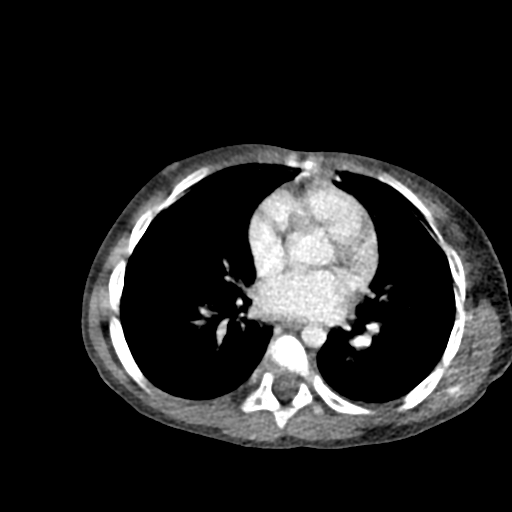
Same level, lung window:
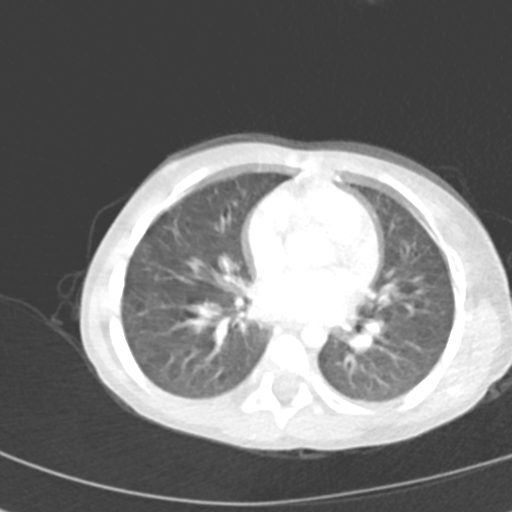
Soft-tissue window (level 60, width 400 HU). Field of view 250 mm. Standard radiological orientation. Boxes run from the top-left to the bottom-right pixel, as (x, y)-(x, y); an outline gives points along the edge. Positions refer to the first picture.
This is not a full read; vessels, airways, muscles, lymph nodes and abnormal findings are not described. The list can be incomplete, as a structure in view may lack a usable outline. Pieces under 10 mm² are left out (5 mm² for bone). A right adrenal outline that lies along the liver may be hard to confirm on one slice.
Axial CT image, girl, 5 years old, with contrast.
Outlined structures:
[{"structure": "spinal canal", "location": ["(273, 376)-(296, 399)"]},
{"structure": "right lung", "location": ["outline (246, 168) (256, 172) (284, 172) (290, 178) (257, 203) (243, 226) (241, 245) (251, 280) (245, 281) (236, 276) (236, 265) (225, 255) (219, 259) (224, 273) (217, 281) (235, 295) (235, 313) (221, 314) (215, 303) (205, 301) (193, 306) (198, 316) (186, 323) (198, 332) (211, 320) (215, 321) (215, 347) (211, 356) (220, 350) (230, 324) (237, 324) (245, 332) (249, 324) (255, 323) (267, 330) (267, 343) (251, 372) (232, 389) (212, 397) (175, 395) (144, 374) (126, 340) (122, 324) (122, 293) (128, 262) (148, 227) (165, 210) (201, 182)"], "area": "53.3 cm²"},
{"structure": "left lung", "location": ["outline (366, 180) (373, 181) (377, 188) (383, 185) (397, 195) (439, 247) (447, 262) (453, 293) (453, 322) (439, 358) (418, 383) (383, 401) (353, 399) (341, 393) (324, 378) (318, 366) (318, 353) (331, 334) (345, 341) (354, 354) (370, 348) (374, 339) (380, 336) (384, 323) (380, 319) (369, 319) (356, 332) (354, 325) (360, 318) (359, 308) (365, 304) (371, 306) (371, 300) (385, 306) (395, 289) (393, 283) (386, 283) (378, 290) (373, 286) (382, 257) (376, 214) (346, 185) with a hole (348, 353) (356, 360) (353, 368) (350, 362) (343, 363)"], "area": "36.7 cm²"},
{"structure": "heart", "location": ["outline (306, 177) (327, 182) (359, 202) (369, 215) (377, 245) (375, 270) (361, 297) (345, 312) (327, 318) (296, 317) (273, 308) (263, 295) (250, 246) (250, 225) (259, 205) (281, 185)"], "area": "34.2 cm²"},
{"structure": "esophagus", "location": ["(282, 317)-(302, 329)"]},
{"structure": "right nipple region", "location": ["(161, 162)-(178, 174)"]},
{"structure": "bones", "location": ["(109, 261)-(124, 304)", "outline (113, 318) (115, 318) (119, 322) (123, 337) (131, 357) (142, 376) (140, 381) (143, 385) (142, 386) (128, 373) (115, 350) (110, 334) (110, 326)", "outline (149, 210) (151, 211) (151, 218) (149, 223) (131, 251) (128, 252) (126, 249) (129, 244) (129, 239) (132, 230) (141, 216)", "outline (202, 170) (205, 170) (205, 173) (202, 177) (183, 189) (175, 196) (171, 194) (175, 187) (184, 179) (197, 172) (201, 174) (203, 172)", "outline (266, 373) (270, 373) (272, 375) (271, 392) (278, 402) (278, 411) (285, 411) (294, 407) (292, 402) (297, 395) (301, 384) (304, 384) (307, 387) (311, 396) (311, 401) (299, 407) (286, 419) (285, 423) (281, 427) (278, 425) (274, 412) (271, 410) (263, 408) (252, 411) (245, 411) (243, 409) (246, 399) (261, 386) (264, 374)", "(268, 335)-(308, 375)", "(303, 161)-(314, 169)", "outline (316, 375) (319, 377) (322, 383) (338, 397) (350, 404) (367, 410) (368, 412) (346, 413) (338, 411) (331, 407) (319, 394) (314, 386) (313, 379)", "outline (381, 177) (385, 180) (387, 179) (390, 181) (398, 182) (409, 190) (428, 210) (430, 213) (431, 221) (402, 192) (387, 181) (382, 180) (380, 178)", "outline (438, 368) (442, 368) (443, 372) (434, 388) (421, 401) (412, 407) (402, 407) (406, 402) (405, 399) (408, 394)", "outline (457, 320) (463, 323) (463, 331) (460, 343) (457, 351) (449, 361) (449, 363) (446, 366) (444, 366) (444, 353) (446, 351) (450, 335)", "outline (449, 249) (452, 250) (459, 258) (463, 268) (465, 283) (465, 294) (463, 297) (460, 288) (452, 274) (448, 254)"]},
{"structure": "skin surface", "location": ["outline (254, 143) (299, 150) (349, 152) (376, 158) (421, 175) (455, 198) (482, 227) (510, 281) (510, 370) (469, 408) (425, 431) (395, 441) (332, 449) (237, 445) (160, 423) (121, 398) (98, 373) (82, 335) (84, 287) (100, 245) (137, 191) (166, 165) (211, 148)"]}]